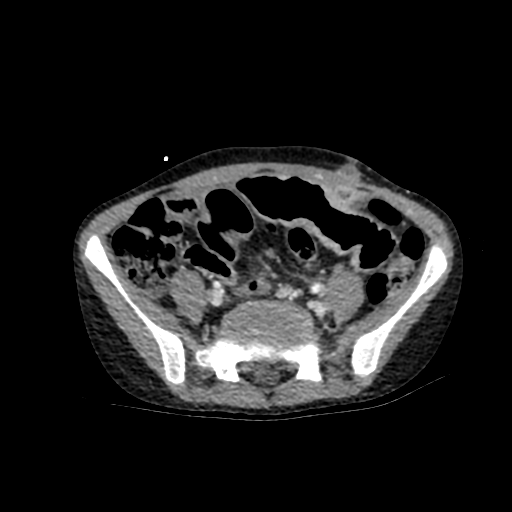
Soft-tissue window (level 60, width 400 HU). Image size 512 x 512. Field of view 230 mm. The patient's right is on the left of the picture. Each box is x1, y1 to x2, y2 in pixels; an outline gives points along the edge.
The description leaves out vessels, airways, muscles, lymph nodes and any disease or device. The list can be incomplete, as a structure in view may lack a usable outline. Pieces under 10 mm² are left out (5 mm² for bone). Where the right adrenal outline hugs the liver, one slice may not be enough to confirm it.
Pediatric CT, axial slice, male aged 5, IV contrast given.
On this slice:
The large bowel is at outline [151, 196, 160, 196, 169, 213, 183, 224, 183, 233, 177, 242, 177, 253, 165, 266, 165, 291, 158, 297, 149, 297, 134, 288, 116, 265, 110, 250, 110, 237, 115, 227, 138, 203]; outline [217, 187, 228, 187, 235, 191, 248, 205, 255, 221, 250, 235, 237, 241, 239, 255, 233, 262, 222, 259, 207, 248, 195, 231, 195, 221, 203, 212, 202, 198, 206, 192]; x1=262 y1=221 x2=277 y2=233; x1=285 y1=225 x2=317 y2=262; outline [408, 225, 420, 227, 425, 235, 425, 249, 417, 263, 413, 277, 407, 286, 397, 295, 376, 305, 370, 305, 366, 299, 365, 282, 372, 273, 383, 268, 398, 253, 402, 232]; x1=365 y1=196 x2=403 y2=226. Small bowel at x1=166 y1=196 x2=199 y2=216; outline [193, 243, 202, 245, 230, 266, 237, 273, 238, 282, 240, 284, 243, 284, 250, 279, 246, 264, 249, 263, 260, 266, 266, 271, 269, 277, 269, 291, 263, 295, 251, 295, 240, 292, 215, 276, 200, 271, 186, 263, 181, 259, 182, 251]; outline [258, 173, 294, 174, 320, 183, 344, 205, 394, 232, 397, 236, 394, 253, 381, 267, 366, 272, 356, 267, 348, 254, 338, 254, 323, 244, 304, 225, 297, 222, 280, 224, 261, 216, 234, 187, 236, 181]. Bone at outline [94, 235, 99, 239, 111, 268, 130, 301, 150, 321, 160, 328, 176, 335, 181, 342, 184, 354, 184, 371, 183, 380, 180, 383, 174, 383, 166, 377, 160, 347, 144, 321, 111, 280, 85, 255, 87, 243]; outline [220, 340, 231, 341, 235, 344, 243, 346, 245, 349, 249, 345, 260, 344, 271, 347, 274, 351, 268, 357, 254, 356, 249, 360, 238, 361, 235, 364, 235, 368, 239, 379, 237, 381, 228, 381, 219, 378, 212, 367, 209, 365, 201, 365, 196, 358, 196, 353, 198, 351, 209, 349]; outline [309, 343, 313, 344, 318, 349, 317, 365, 321, 378, 318, 381, 310, 379, 298, 379, 296, 375, 298, 372, 299, 364, 296, 361, 287, 360, 284, 357, 277, 354, 277, 352, 291, 350, 301, 345, 304, 346]; outline [434, 246, 439, 247, 445, 256, 446, 267, 444, 271, 402, 314, 388, 332, 380, 348, 375, 368, 366, 375, 355, 373, 352, 364, 352, 354, 357, 340, 385, 323, 407, 301, 420, 282, 430, 252]. The body surface (skin) is at outline [284, 145, 322, 148, 352, 157, 429, 200, 449, 218, 461, 246, 462, 276, 453, 316, 437, 350, 413, 379, 389, 394, 360, 403, 295, 413, 247, 415, 190, 411, 155, 405, 129, 394, 102, 365, 83, 320, 74, 274, 74, 242, 81, 224, 101, 204, 193, 156, 227, 147].